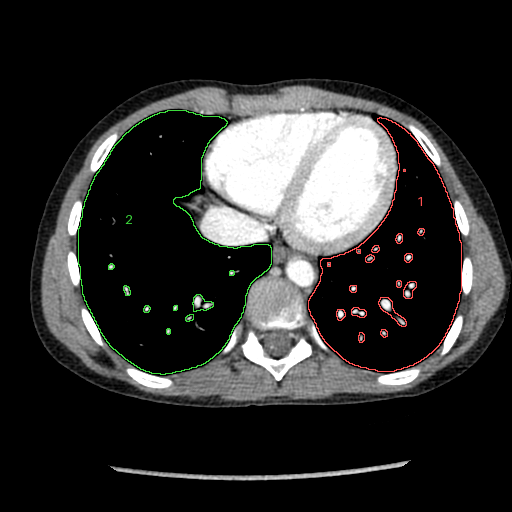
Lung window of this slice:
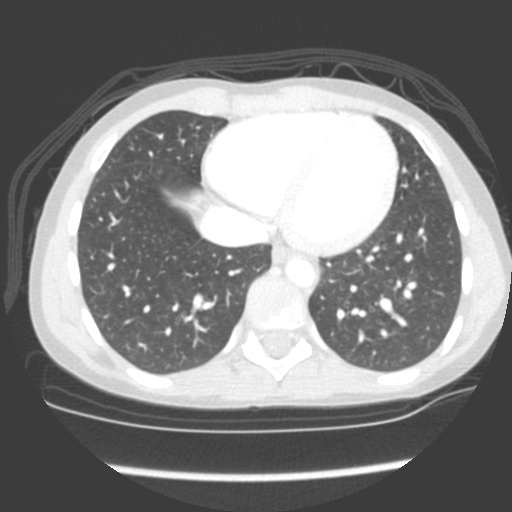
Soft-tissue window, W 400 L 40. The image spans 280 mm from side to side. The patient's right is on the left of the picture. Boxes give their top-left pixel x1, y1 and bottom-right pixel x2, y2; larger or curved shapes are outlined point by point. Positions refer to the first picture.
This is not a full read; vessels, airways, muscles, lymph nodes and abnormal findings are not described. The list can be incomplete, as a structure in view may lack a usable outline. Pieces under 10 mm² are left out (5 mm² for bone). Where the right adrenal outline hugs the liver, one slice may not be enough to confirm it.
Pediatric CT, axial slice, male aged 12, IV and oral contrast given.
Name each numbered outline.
1: left lung
2: right lung
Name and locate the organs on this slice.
- Right lung: outline [167, 110, 219, 116, 227, 121, 205, 148, 201, 158, 200, 188, 176, 197, 173, 202, 190, 215, 200, 235, 210, 242, 234, 248, 270, 245, 271, 264, 250, 284, 241, 317, 218, 353, 196, 367, 160, 374, 140, 369, 125, 359, 100, 332, 82, 294, 78, 228, 90, 185, 114, 145, 142, 120] with a hole [197, 294, 213, 305, 194, 311, 192, 303]
- Heart: outline [292, 112, 365, 116, 380, 126, 393, 148, 394, 184, 385, 212, 365, 235, 339, 251, 325, 254, 303, 252, 281, 241, 241, 229, 220, 213, 208, 194, 204, 161, 209, 145, 221, 131, 251, 117]
- Spinal canal: outline [277, 330, 284, 331, 290, 338, 289, 348, 284, 353, 279, 355, 270, 353, 264, 346, 264, 339, 266, 335, 270, 332]
- Esophagus: x1=273 y1=243 x2=287 y2=260
- Left lung: outline [379, 117, 395, 122, 410, 133, 433, 163, 453, 208, 461, 242, 461, 291, 445, 336, 426, 357, 394, 371, 368, 369, 343, 359, 324, 341, 308, 309, 308, 300, 322, 272, 320, 260, 357, 247, 378, 227, 392, 204, 399, 169, 398, 153, 387, 130, 377, 121] with a hole [410, 281, 414, 281, 416, 286, 412, 296, 406, 298, 403, 290] with a hole [381, 297, 392, 302, 394, 312, 405, 320, 404, 326, 380, 307] with a hole [354, 307, 363, 309, 366, 314, 363, 317, 353, 315, 351, 310]
- Skeleton: x1=67 y1=252 x2=79 y2=284; x1=68 y1=202 x2=81 y2=234; x1=82 y1=309 x2=101 y2=344; outline [114, 134, 116, 138, 103, 161, 98, 168, 92, 170, 91, 163, 97, 149, 110, 136]; outline [128, 369, 135, 369, 152, 376, 165, 378, 168, 379, 171, 383, 166, 387, 160, 388, 146, 386, 136, 381, 128, 373]; x1=225 y1=333 x2=235 y2=350; outline [251, 332, 261, 346, 263, 355, 272, 360, 280, 360, 287, 357, 292, 349, 302, 339, 309, 345, 311, 353, 307, 357, 291, 366, 281, 378, 277, 380, 265, 367, 252, 361, 244, 354, 242, 346, 247, 341, 248, 336]; x1=267 y1=317 x2=296 y2=327; x1=312 y1=327 x2=324 y2=347; outline [414, 369, 418, 370, 417, 375, 411, 381, 404, 384, 384, 384, 378, 380, 381, 376, 384, 375]; outline [410, 126, 420, 131, 432, 144, 439, 156, 438, 164, 426, 152, 411, 130]; x1=442 y1=317 x2=462 y2=353; x1=455 y1=202 x2=468 y2=234; x1=462 y1=258 x2=472 y2=293
- Outer skin contour: outline [296, 78, 345, 80, 389, 92, 428, 116, 469, 161, 491, 198, 510, 245, 511, 256, 510, 299, 499, 328, 482, 355, 460, 375, 425, 393, 344, 405, 192, 407, 157, 403, 98, 387, 60, 364, 43, 345, 33, 322, 30, 273, 44, 207, 79, 141, 119, 104, 158, 84, 194, 79, 257, 84]